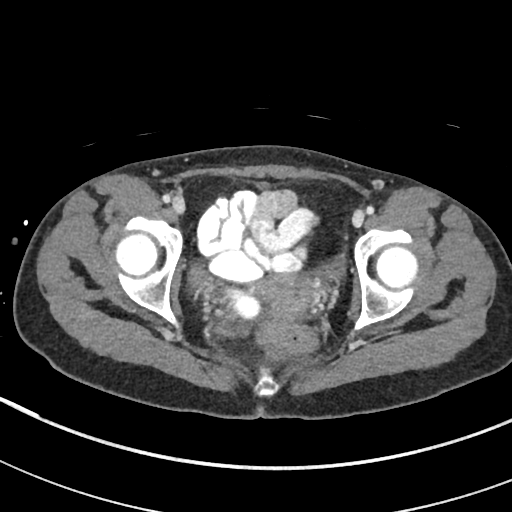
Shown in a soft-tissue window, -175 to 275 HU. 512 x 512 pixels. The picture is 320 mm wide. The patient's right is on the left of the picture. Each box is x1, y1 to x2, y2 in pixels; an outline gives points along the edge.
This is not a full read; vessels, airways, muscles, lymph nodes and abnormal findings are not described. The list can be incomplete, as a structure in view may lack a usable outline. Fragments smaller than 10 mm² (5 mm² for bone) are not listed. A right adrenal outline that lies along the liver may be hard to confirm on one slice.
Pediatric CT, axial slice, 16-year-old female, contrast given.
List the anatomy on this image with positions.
- Small intestine: outline [237, 189, 253, 190, 258, 195, 266, 190, 290, 189, 296, 193, 301, 208, 312, 210, 320, 218, 303, 269, 298, 274, 264, 277, 255, 283, 254, 293, 263, 313, 255, 323, 218, 307, 211, 300, 206, 292, 210, 273, 197, 248, 196, 229, 203, 212, 217, 198]
- Large intestine: x1=211 y1=312 x2=251 y2=340
- Urinary bladder: x1=187 y1=267 x2=207 y2=290; x1=320 y1=257 x2=345 y2=278
- Rectum: x1=254 y1=320 x2=320 y2=363
- Uterus and cervix: x1=256 y1=277 x2=308 y2=320
- Right femoral head: x1=115 y1=234 x2=156 y2=274
- Left femoral head: x1=376 y1=247 x2=418 y2=287
- Other bones: outline [137, 216, 149, 220, 162, 220, 170, 227, 178, 230, 181, 235, 181, 251, 169, 287, 169, 306, 175, 318, 174, 323, 133, 300, 120, 283, 119, 274, 133, 279, 145, 278, 160, 271, 166, 263, 166, 247, 161, 245, 154, 235, 149, 232, 126, 228, 128, 222]; x1=260 y1=376 x2=271 y2=383; x1=260 y1=389 x2=273 y2=394; outline [372, 229, 383, 231, 400, 229, 409, 235, 411, 241, 407, 243, 387, 243, 371, 253, 367, 257, 365, 266, 367, 276, 389, 291, 399, 291, 408, 285, 413, 292, 409, 301, 397, 313, 356, 329, 356, 322, 362, 310, 362, 292, 354, 250, 358, 240]
- Skin surface: outline [256, 144, 315, 150, 406, 176, 450, 196, 476, 214, 510, 255, 510, 365, 442, 395, 386, 411, 336, 419, 222, 419, 152, 407, 75, 381, 52, 367, 20, 336, 12, 313, 16, 278, 30, 237, 57, 202, 81, 184, 126, 164, 196, 150]